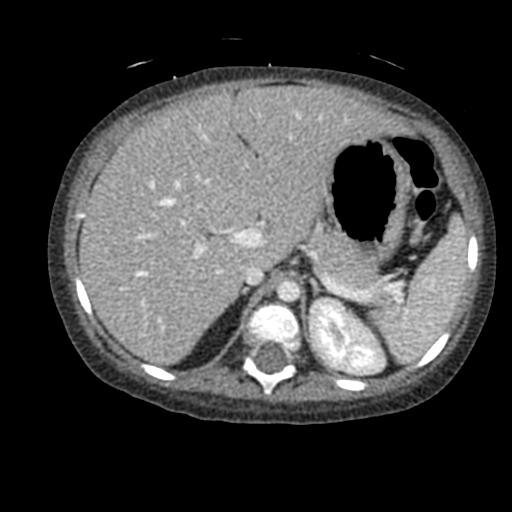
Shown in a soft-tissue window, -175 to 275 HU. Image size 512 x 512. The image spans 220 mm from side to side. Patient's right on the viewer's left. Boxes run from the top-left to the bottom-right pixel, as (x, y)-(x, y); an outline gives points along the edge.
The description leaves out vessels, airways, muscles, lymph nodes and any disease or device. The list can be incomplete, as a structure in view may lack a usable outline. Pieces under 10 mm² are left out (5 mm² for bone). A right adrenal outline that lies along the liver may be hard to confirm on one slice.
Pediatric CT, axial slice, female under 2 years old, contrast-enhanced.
Structures:
- Liver: outline (282, 84) (329, 90) (397, 120) (416, 135) (361, 133) (333, 145) (321, 165) (318, 204) (305, 235) (288, 253) (268, 265) (252, 263) (227, 301) (176, 358) (169, 362) (150, 361) (128, 348) (102, 323) (84, 287) (77, 248) (94, 182) (120, 144) (156, 117) (178, 106) (230, 90)
- Vertebral canal: (255, 342)-(284, 372)
- Left adrenal: (302, 274)-(325, 295)
- Left kidney: outline (320, 296) (338, 299) (367, 326) (384, 355) (385, 365) (380, 373) (351, 375) (341, 369) (332, 368) (321, 357) (308, 330) (310, 305)
- Pancreas: (317, 232)-(377, 289)
- Stomach: outline (366, 135) (378, 138) (395, 154) (409, 180) (399, 245) (394, 254) (381, 263) (335, 226) (324, 194) (324, 169) (331, 151) (345, 140)
- Spleen: outline (452, 212) (461, 215) (466, 240) (466, 271) (461, 296) (434, 342) (416, 359) (398, 363) (370, 313) (375, 308) (406, 305) (414, 273) (446, 233)
- Large bowel: outline (387, 134) (407, 137) (419, 136) (429, 142) (435, 150) (436, 166) (443, 177) (442, 184) (436, 192) (439, 200) (438, 209) (422, 229) (421, 244) (413, 248) (409, 245) (409, 235) (415, 215) (411, 204) (412, 180) (406, 165) (387, 142)
- Bone: (76, 279)-(90, 313); (143, 365)-(173, 379); outline (247, 358) (249, 358) (253, 362) (255, 367) (260, 372) (267, 375) (278, 373) (289, 365) (291, 365) (294, 368) (294, 371) (289, 377) (277, 381) (270, 389) (270, 391) (267, 393) (265, 391) (266, 388) (263, 384) (244, 368); (250, 305)-(297, 348); (336, 379)-(364, 390); outline (444, 334) (448, 335) (440, 351) (426, 363) (418, 365) (426, 352); (467, 237)-(477, 269)
- Body surface (skin): outline (233, 65) (316, 67) (383, 80) (434, 108) (455, 129) (473, 155) (485, 180) (493, 211) (495, 284) (485, 322) (467, 358) (451, 380) (425, 401) (395, 413) (323, 424) (205, 420) (158, 407) (109, 385) (86, 365) (72, 344) (52, 295) (47, 265) (52, 207) (71, 155) (104, 116) (137, 92) (198, 70)